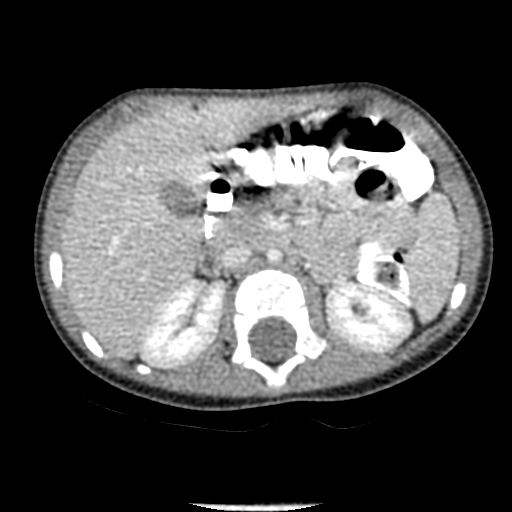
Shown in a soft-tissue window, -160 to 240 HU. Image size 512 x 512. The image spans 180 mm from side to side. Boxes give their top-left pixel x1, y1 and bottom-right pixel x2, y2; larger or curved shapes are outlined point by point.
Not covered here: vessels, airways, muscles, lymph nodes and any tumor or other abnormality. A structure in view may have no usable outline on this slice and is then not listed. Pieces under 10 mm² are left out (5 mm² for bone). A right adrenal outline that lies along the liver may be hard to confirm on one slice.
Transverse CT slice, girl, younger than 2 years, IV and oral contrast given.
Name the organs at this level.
Spinal canal, liver, gallbladder, spleen, duodenum, small intestine, large intestine, right kidney and left kidney.
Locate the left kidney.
Outline [344, 281, 378, 288, 394, 297, 407, 310, 412, 329, 393, 350, 377, 355, 359, 353, 343, 344, 333, 334, 326, 319, 326, 295, 333, 284].
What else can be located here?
Spinal canal: outline [272, 321, 282, 322, 290, 326, 295, 332, 295, 341, 290, 352, 283, 357, 278, 359, 264, 359, 252, 351, 249, 344, 249, 337, 253, 329, 258, 325]
Liver: outline [222, 100, 290, 100, 305, 106, 235, 141, 209, 160, 198, 175, 171, 177, 161, 184, 159, 198, 163, 209, 176, 219, 195, 220, 199, 224, 194, 273, 190, 279, 172, 288, 154, 307, 141, 328, 136, 352, 122, 359, 110, 352, 86, 324, 68, 290, 63, 227, 74, 185, 94, 150, 126, 124, 168, 106]
Gallbladder: outline [179, 177, 193, 179, 203, 188, 206, 197, 206, 204, 203, 212, 197, 217, 179, 217, 166, 206, 162, 199, 161, 192, 165, 184, 170, 180]
Spleen: outline [438, 192, 447, 197, 455, 212, 459, 257, 455, 279, 444, 303, 429, 320, 422, 323, 412, 298, 405, 252, 414, 241, 420, 205, 426, 198]
Duodenum: outline [230, 221, 250, 221, 278, 232, 300, 231, 318, 236, 342, 254, 346, 270, 334, 280, 317, 283, 306, 261, 297, 254, 274, 248, 253, 251, 245, 247, 227, 246, 220, 257, 220, 273, 216, 276, 205, 275, 199, 270, 197, 263, 200, 248, 203, 244, 210, 243, 223, 225]
Small intestine: x1=240 y1=187 x2=272 y2=202; outline [364, 169, 380, 170, 392, 181, 399, 197, 399, 207, 396, 212, 389, 213, 369, 206, 356, 196, 353, 190, 353, 181, 356, 175]
Large intestine: outline [321, 108, 363, 111, 391, 120, 430, 160, 434, 180, 429, 190, 414, 201, 404, 201, 385, 171, 361, 167, 349, 157, 336, 164, 332, 181, 235, 187, 231, 209, 221, 216, 212, 238, 206, 239, 203, 220, 208, 204, 206, 171, 210, 164, 243, 140, 293, 116]; outline [365, 241, 379, 242, 401, 253, 411, 302, 409, 305, 406, 305, 387, 289, 365, 283, 356, 278, 360, 251]
Right kidney: outline [195, 279, 221, 279, 225, 282, 221, 321, 215, 339, 198, 358, 184, 365, 167, 369, 146, 365, 137, 350, 142, 328, 178, 287]
Bones: x1=50 y1=253 x2=62 y2=286; x1=83 y1=332 x2=102 y2=356; x1=136 y1=366 x2=149 y2=373; outline [263, 270, 279, 271, 297, 280, 302, 289, 309, 326, 315, 337, 325, 342, 315, 358, 305, 355, 303, 361, 287, 373, 285, 381, 279, 386, 269, 385, 267, 379, 255, 369, 232, 360, 238, 345, 234, 324, 234, 317, 238, 313, 235, 305, 236, 293, 248, 276] with a hole [268, 315, 282, 316, 297, 333, 297, 354, 275, 374, 250, 356, 247, 342, 248, 330, 259, 318]; x1=451 y1=283 x2=465 y2=307
Skin surface: outline [346, 81, 383, 86, 423, 108, 454, 141, 479, 183, 491, 223, 492, 266, 483, 303, 456, 345, 418, 374, 369, 395, 339, 401, 230, 411, 193, 410, 157, 403, 118, 389, 85, 368, 64, 345, 46, 314, 33, 263, 34, 225, 42, 188, 54, 158, 75, 127, 110, 99, 140, 88, 275, 87]